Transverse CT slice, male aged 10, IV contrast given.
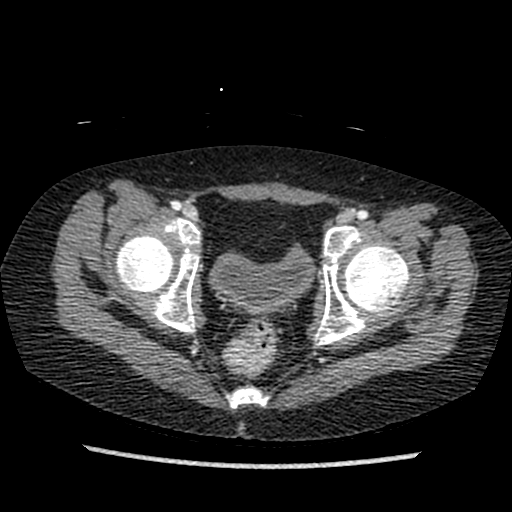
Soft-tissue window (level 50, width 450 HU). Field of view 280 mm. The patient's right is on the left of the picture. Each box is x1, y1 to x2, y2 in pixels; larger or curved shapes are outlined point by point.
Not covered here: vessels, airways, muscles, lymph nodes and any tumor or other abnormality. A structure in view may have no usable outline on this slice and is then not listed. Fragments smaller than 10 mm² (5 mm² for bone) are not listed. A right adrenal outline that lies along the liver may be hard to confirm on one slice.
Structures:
| Organ or tissue | Where |
|---|---|
| Right femoral head | outline [139, 237, 150, 237, 157, 240, 166, 248, 171, 258, 170, 270, 165, 281, 158, 287, 147, 291, 139, 291, 127, 286, 121, 279, 117, 266, 118, 255, 122, 248, 131, 240]; 7.1 cm² |
| Urinary bladder | outline [294, 244, 300, 245, 309, 253, 314, 265, 314, 277, 309, 288, 292, 301, 271, 310, 249, 311, 223, 302, 212, 289, 210, 270, 223, 253, 236, 250, 255, 262, 267, 264, 277, 262]; 15.1 cm² |
| Rectum | outline [259, 316, 268, 318, 274, 324, 277, 350, 272, 362, 259, 375, 252, 379, 240, 379, 230, 374, 226, 369, 222, 360, 222, 351, 254, 318]; 7.5 cm² |
| Left femoral head | outline [371, 247, 384, 247, 396, 252, 403, 260, 407, 274, 406, 286, 401, 296, 389, 307, 378, 311, 367, 310, 356, 304, 350, 298, 345, 284, 345, 271, 350, 261, 361, 250]; 9.6 cm² |
| Other bones | outline [186, 248, 188, 248, 192, 254, 196, 254, 199, 257, 190, 294, 192, 299, 191, 306, 196, 311, 196, 317, 193, 322, 195, 325, 193, 327, 194, 332, 187, 334, 184, 331, 163, 323, 154, 314, 157, 309, 156, 303, 160, 299, 159, 296, 163, 292, 166, 293, 176, 280, 180, 270, 180, 260]; outline [177, 218, 181, 218, 186, 223, 194, 224, 200, 230, 201, 240, 198, 243, 183, 244, 176, 237, 176, 230, 165, 230, 165, 227]; outline [249, 387, 258, 390, 263, 398, 267, 397, 265, 404, 262, 405, 251, 399, 248, 403, 239, 403, 236, 407, 233, 408, 230, 405, 227, 396, 229, 395, 231, 397, 237, 390]; outline [340, 226, 354, 227, 359, 234, 360, 241, 353, 240, 351, 246, 337, 258, 336, 284, 343, 298, 357, 312, 355, 315, 358, 318, 366, 319, 363, 322, 364, 327, 358, 331, 331, 343, 317, 345, 313, 342, 313, 337, 321, 325, 326, 304, 323, 267, 325, 264, 328, 267, 332, 265, 330, 257, 324, 255, 324, 241, 326, 233, 331, 228] |
| Skin surface | outline [225, 145, 302, 148, 388, 168, 465, 196, 510, 231, 510, 299, 489, 359, 476, 384, 464, 397, 424, 417, 348, 439, 273, 443, 181, 433, 98, 411, 53, 389, 31, 373, 20, 354, 1, 298, 0, 264, 1, 256, 32, 205, 55, 183, 87, 168, 166, 152] |